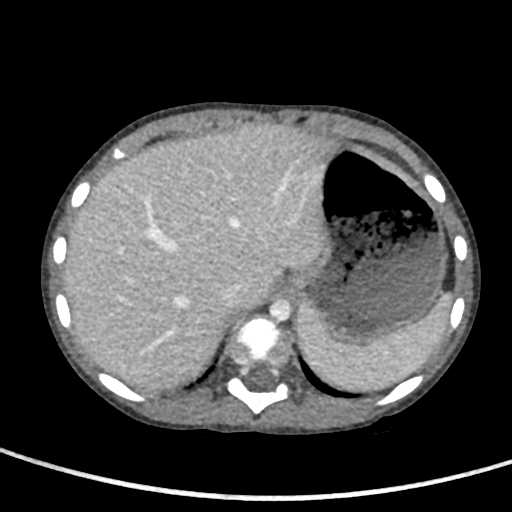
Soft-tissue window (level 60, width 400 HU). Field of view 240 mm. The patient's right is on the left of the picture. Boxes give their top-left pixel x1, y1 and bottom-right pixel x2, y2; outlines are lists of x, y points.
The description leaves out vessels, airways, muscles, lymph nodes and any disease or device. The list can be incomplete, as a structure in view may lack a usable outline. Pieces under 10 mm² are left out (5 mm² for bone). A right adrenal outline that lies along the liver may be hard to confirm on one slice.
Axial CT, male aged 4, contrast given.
Structures:
| Label | Position |
|---|---|
| Liver | outline [252, 123, 286, 126, 339, 144, 319, 173, 318, 210, 322, 235, 319, 254, 305, 265, 286, 267, 263, 300, 235, 305, 227, 314, 213, 352, 195, 373, 156, 387, 135, 385, 109, 373, 86, 351, 66, 291, 69, 237, 84, 202, 108, 172, 142, 152] |
| Spinal canal | x1=247 y1=365 x2=272 y2=390 |
| Stomach | outline [342, 147, 354, 148, 371, 156, 415, 187, 435, 209, 444, 238, 443, 276, 428, 308, 414, 321, 362, 345, 346, 344, 331, 335, 308, 300, 286, 281, 289, 275, 313, 263, 323, 249, 321, 175, 328, 160] |
| Spleen | outline [446, 292, 452, 296, 451, 306, 439, 340, 416, 369, 389, 386, 370, 391, 337, 387, 315, 371, 300, 344, 298, 310, 304, 300, 335, 341, 346, 346, 363, 347, 420, 321] |
| Left lung | outline [306, 368, 315, 378, 331, 391, 324, 390, 315, 385, 309, 379, 305, 369] |
| Bones | x1=53 y1=237 x2=66 y2=263; x1=56 y1=295 x2=70 y2=326; x1=71 y1=183 x2=89 y2=206; outline [100, 374, 105, 374, 116, 379, 143, 399, 131, 400, 118, 395, 103, 384, 99, 378]; x1=114 y1=149 x2=123 y2=158; outline [234, 378, 238, 379, 248, 391, 257, 393, 275, 392, 278, 386, 283, 384, 287, 388, 286, 397, 268, 404, 256, 413, 245, 402, 231, 393, 228, 389, 228, 383]; x1=238 y1=318 x2=278 y2=358; outline [418, 376, 421, 377, 421, 380, 410, 392, 391, 402, 383, 404, 378, 403, 402, 382]; x1=424 y1=175 x2=444 y2=201; x1=450 y1=298 x2=464 y2=327; x1=454 y1=236 x2=466 y2=260 |
| Skin surface | outline [210, 101, 322, 104, 370, 114, 417, 143, 451, 184, 470, 222, 477, 245, 480, 266, 477, 311, 452, 363, 428, 391, 406, 408, 366, 427, 336, 433, 166, 432, 147, 427, 112, 406, 84, 382, 65, 358, 46, 317, 40, 282, 44, 238, 60, 197, 94, 152, 128, 124, 165, 108] |